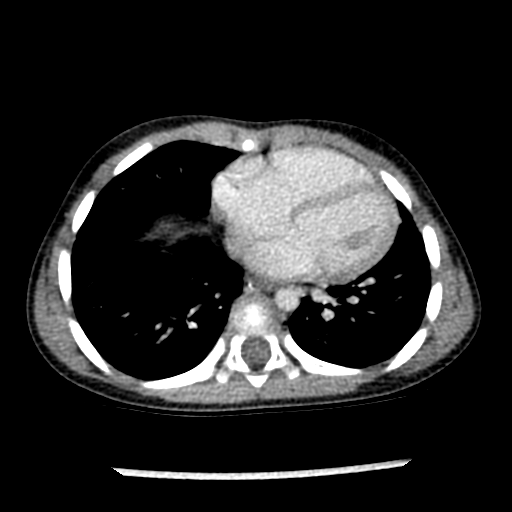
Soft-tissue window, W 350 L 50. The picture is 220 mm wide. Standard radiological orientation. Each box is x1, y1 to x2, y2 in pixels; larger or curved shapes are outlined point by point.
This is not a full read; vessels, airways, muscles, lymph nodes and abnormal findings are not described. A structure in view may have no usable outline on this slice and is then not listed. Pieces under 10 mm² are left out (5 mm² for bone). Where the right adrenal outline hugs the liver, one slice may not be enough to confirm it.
CT, axial slice, 4-year-old boy, with intravenous and oral contrast.
Anatomy:
The right lung is at outline [179, 141, 222, 147, 237, 154, 209, 181, 204, 210, 164, 208, 149, 220, 133, 241, 140, 249, 158, 254, 171, 254, 173, 248, 191, 243, 209, 244, 239, 268, 241, 290, 229, 304, 221, 332, 197, 364, 175, 375, 146, 379, 126, 373, 110, 363, 84, 331, 72, 299, 72, 250, 100, 192, 148, 154]. The liver is at outline [164, 213, 175, 213, 207, 218, 217, 226, 220, 233, 219, 235, 213, 235, 210, 233, 193, 233, 182, 236, 175, 241, 151, 240, 148, 236, 150, 228, 157, 218]. Heart: outline [295, 144, 323, 146, 356, 159, 375, 175, 393, 204, 397, 227, 385, 252, 372, 267, 350, 279, 281, 282, 256, 275, 233, 256, 228, 246, 226, 227, 214, 214, 212, 186, 222, 171, 247, 156]. Spinal canal: outline [253, 337, 261, 337, 265, 339, 268, 342, 270, 349, 270, 354, 266, 363, 258, 369, 251, 368, 245, 362, 241, 354, 242, 344, 246, 340]. Esophagus at x1=259 y1=280 x2=283 y2=291. The left lung is at outline [403, 211, 409, 215, 421, 238, 429, 271, 425, 307, 412, 335, 385, 359, 362, 366, 327, 361, 303, 349, 290, 330, 290, 319, 303, 300, 318, 304, 321, 307, 319, 316, 325, 322, 336, 317, 340, 306, 357, 305, 361, 296, 365, 296, 378, 281, 369, 272, 396, 241]; x1=333 y1=288 x2=349 y2=299. Bones: x1=58 y1=251 x2=70 y2=301; outline [71, 320, 78, 324, 89, 342, 106, 365, 108, 371, 105, 371, 97, 366, 82, 351, 71, 331, 69, 325]; x1=72 y1=192 x2=93 y2=231; outline [145, 143, 149, 143, 151, 145, 151, 148, 146, 153, 120, 172, 114, 173, 114, 170, 117, 165, 126, 156]; outline [220, 339, 223, 340, 224, 350, 214, 364, 211, 375, 206, 379, 176, 388, 150, 388, 144, 385, 147, 382, 171, 378, 193, 369, 209, 355]; x1=216 y1=373 x2=227 y2=383; x1=226 y1=335 x2=248 y2=372; x1=243 y1=304 x2=265 y2=330; x1=244 y1=141 x2=251 y2=148; x1=247 y1=375 x2=267 y2=387; x1=265 y1=335 x2=286 y2=370; outline [287, 335, 289, 335, 292, 340, 310, 356, 330, 364, 358, 370, 358, 372, 355, 374, 346, 375, 325, 375, 308, 371, 286, 347, 284, 339]; x1=288 y1=370 x2=298 y2=378; x1=381 y1=171 x2=411 y2=207; outline [421, 329, 424, 329, 426, 331, 426, 334, 417, 350, 407, 360, 397, 367, 388, 369, 387, 368, 399, 352]; x1=423 y1=226 x2=439 y2=267; x1=426 y1=283 x2=442 y2=320. The skin surface is at outline [179, 115, 246, 120, 332, 120, 363, 128, 395, 147, 425, 181, 471, 267, 479, 293, 480, 317, 477, 329, 464, 350, 429, 379, 388, 395, 306, 408, 215, 416, 167, 413, 121, 403, 87, 391, 57, 372, 37, 348, 27, 320, 28, 282, 41, 242, 74, 179, 99, 148, 138, 124].